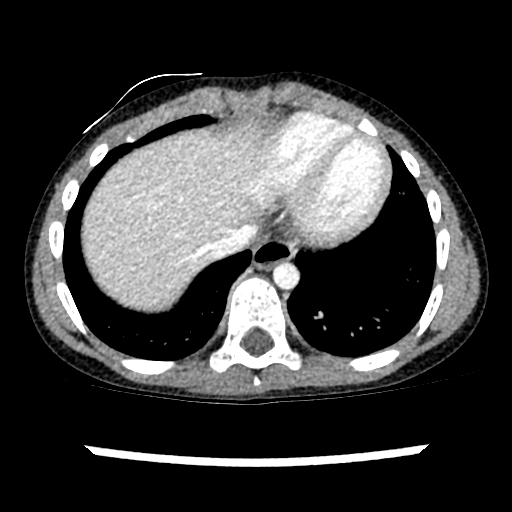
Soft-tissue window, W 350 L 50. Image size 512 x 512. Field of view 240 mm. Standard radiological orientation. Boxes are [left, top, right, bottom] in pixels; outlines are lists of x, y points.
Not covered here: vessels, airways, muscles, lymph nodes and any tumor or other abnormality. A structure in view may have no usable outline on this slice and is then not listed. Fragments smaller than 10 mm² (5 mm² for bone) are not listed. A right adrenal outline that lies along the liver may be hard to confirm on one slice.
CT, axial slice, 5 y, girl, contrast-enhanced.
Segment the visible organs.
The vertebral canal is at [242, 326, 272, 355]. The right lung is at outline 122,147 126,151 101,172 89,190 77,226 81,265 89,282 103,299 132,316 153,320 165,318 184,303 198,277 211,266 242,253 249,256 249,262 229,283 223,311 210,335 196,349 180,357 151,359 134,355 100,338 84,320 66,277 64,236 72,207 96,167 112,151; outline 193,116 205,117 208,121 200,125 182,126 167,133 163,133 152,139 146,139 154,131 160,128 163,128 172,123 179,122 181,120. Left lung at outline 392,154 403,163 413,179 427,207 433,231 435,260 427,298 413,324 396,339 390,337 387,343 369,344 367,339 350,329 347,335 357,343 356,347 340,342 333,345 329,341 324,347 319,347 302,334 288,310 290,297 304,274 297,257 301,254 326,255 336,261 347,261 353,270 373,262 376,254 368,252 367,248 374,227 392,195 with a hole 374,302 384,303 392,311 387,314 378,308 374,312 384,321 383,333 370,329 375,324 369,318 with a hole 320,308 327,319 331,313 334,315 333,331 329,327 327,332 323,332 311,318 310,315. Heart: outline 295,110 323,114 371,136 385,147 391,162 391,188 375,219 365,230 332,248 307,247 286,235 268,219 252,191 251,169 259,137 279,114. Esophagus: [252, 238, 295, 272]. Liver: outline 256,119 261,122 261,127 249,159 248,186 254,203 273,233 258,237 239,251 201,267 167,311 140,312 107,296 91,277 80,242 82,214 100,179 124,155 161,137 202,128 228,132. Bone: [48, 222, 63, 256]; outline 61,283 66,286 71,295 81,319 83,329 80,329 76,326 58,296 57,286; [62, 181, 77, 208]; [90, 145, 107, 164]; [124, 360, 170, 373]; outline 251,278 264,281 277,295 284,319 285,340 299,362 295,369 278,362 264,367 249,367 234,363 218,371 210,363 223,346 228,334 232,296 240,284 with a hole 254,325 267,330 274,340 274,346 259,357 250,355 239,344 244,332; outline 387,350 394,350 397,352 397,354 390,362 385,365 370,370 360,370 352,365 352,362 356,359; [360, 120, 375, 134]; [402, 152, 419, 175]; outline 437,286 441,288 441,300 428,325 422,331 420,331 420,319 432,291; [428, 191, 440, 220]; [436, 230, 449, 267]. Body surface (skin): outline 281,71 324,76 370,96 413,128 443,162 473,213 486,254 487,296 473,331 447,358 411,379 370,391 313,399 212,403 161,398 102,382 67,364 39,334 28,307 24,280 30,226 49,182 65,157 100,117 164,84 193,76 248,76.